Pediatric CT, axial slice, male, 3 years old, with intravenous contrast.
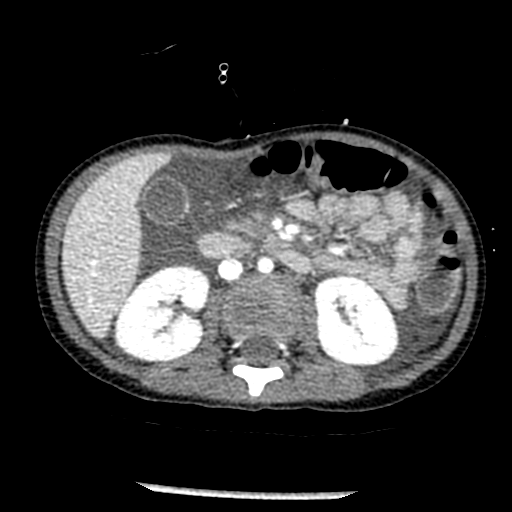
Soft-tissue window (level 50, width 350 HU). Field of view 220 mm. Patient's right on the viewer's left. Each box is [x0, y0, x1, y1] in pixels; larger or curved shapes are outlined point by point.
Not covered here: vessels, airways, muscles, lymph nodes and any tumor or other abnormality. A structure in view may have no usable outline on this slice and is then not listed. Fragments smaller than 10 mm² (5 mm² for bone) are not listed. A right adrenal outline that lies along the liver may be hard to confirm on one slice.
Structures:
| Organ or tissue | Where |
|---|---|
| Liver | outline 156,152 167,152 171,156 151,173 139,192 137,210 141,235 134,282 114,314 108,333 96,337 82,324 68,297 62,261 66,223 77,198 103,171 126,158 |
| Right kidney | outline 180,266 199,271 208,281 207,296 199,309 186,307 176,293 167,299 173,320 188,316 201,324 202,332 197,345 184,355 161,361 141,359 128,353 115,338 116,322 126,300 154,273 |
| Gallbladder | outline 158,176 169,176 176,179 184,186 188,196 187,209 184,215 179,221 168,226 160,225 149,219 142,206 142,197 146,186 |
| Duodenum | outline 208,232 222,232 231,234 252,243 253,246 248,253 243,251 236,251 220,258 207,257 199,250 198,239 200,236; outline 275,248 287,248 294,250 308,258 310,261 309,271 307,273 300,273 287,266 272,254 271,251 |
| Pancreas | [227, 220, 259, 237] |
| Large intestine | outline 313,138 344,140 392,154 407,165 409,181 393,189 338,193 330,189 313,190 303,173 293,178 276,173 258,178 247,168 253,156 263,154 276,141 295,139 303,144; outline 424,189 432,191 447,208 458,235 462,260 461,279 455,296 441,313 434,315 429,315 421,309 416,294 419,259 430,224 430,216 419,198 |
| Small intestine | outline 391,191 404,193 425,214 423,244 416,256 415,277 407,285 407,306 399,312 367,280 347,273 325,271 313,263 316,256 325,254 344,259 366,259 391,267 394,265 392,247 400,239 399,235 389,233 382,244 377,244 361,237 354,226 343,221 326,225 312,223 282,208 286,202 299,198 316,204 323,192 339,196 379,196 |
| Left kidney | outline 337,276 362,280 385,304 398,335 394,352 385,360 367,365 345,363 331,357 321,346 317,335 315,293 323,280 |
| Bones | outline 239,364 254,368 278,367 283,374 281,377 277,379 273,379 266,382 258,395 252,395 249,392 249,386 246,380 233,372 233,368 |
| Skin surface | outline 316,124 353,126 416,152 434,164 466,202 483,244 485,294 472,340 445,377 407,399 368,411 219,409 136,397 91,375 61,348 40,310 35,283 35,248 45,208 57,187 74,168 110,145 144,135 173,133 221,138 283,132 |